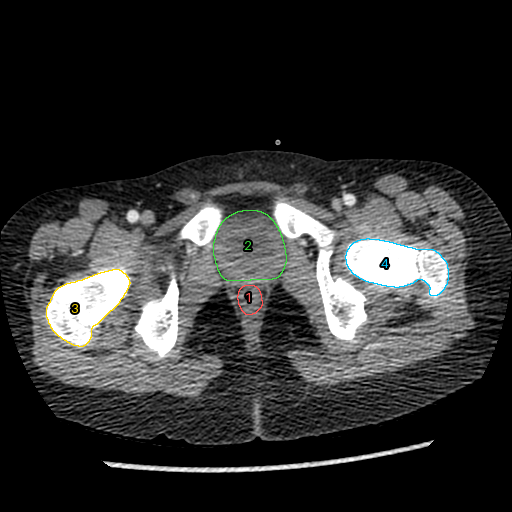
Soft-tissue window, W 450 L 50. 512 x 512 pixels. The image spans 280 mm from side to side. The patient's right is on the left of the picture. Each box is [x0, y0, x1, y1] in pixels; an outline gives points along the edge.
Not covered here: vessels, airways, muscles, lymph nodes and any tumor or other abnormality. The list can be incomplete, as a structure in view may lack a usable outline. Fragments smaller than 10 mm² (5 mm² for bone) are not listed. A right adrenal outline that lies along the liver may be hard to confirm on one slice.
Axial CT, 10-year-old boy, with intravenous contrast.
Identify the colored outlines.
1: rectum
2: urinary bladder
3: right proximal femur
4: left proximal femur
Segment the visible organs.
| Structure | Location |
|---|---|
| Right proximal femur | outline 112,269 119,269 125,273 130,283 119,303 92,327 89,341 83,346 78,346 58,336 50,327 46,317 46,307 54,291 66,283; 11.9 cm² |
| Urinary bladder | outline 242,210 261,211 278,227 286,254 284,268 278,277 226,280 220,275 213,255 215,234 226,217; 13.1 cm² |
| Rectum | [237, 285, 262, 314]; 1.9 cm² |
| Left proximal femur | outline 366,238 389,241 416,249 435,250 447,263 448,280 444,289 437,295 430,295 429,286 421,279 394,287 359,278 348,268 345,255 353,242; 12.0 cm² |
| Other bones | outline 173,281 178,289 178,331 175,343 168,354 161,357 156,351 151,350 146,345 142,337 135,330 135,327 145,306 149,302 159,302 166,294; [182, 207, 220, 245]; outline 279,203 285,203 308,215 332,235 328,244 332,251 328,262 332,279 335,281 341,278 349,282 365,298 363,309 366,318 355,330 351,340 335,336 327,323 316,277 316,266 320,250 323,248 307,232 294,238 283,233 275,216 275,207 |
| Skin surface | outline 250,150 283,150 329,160 426,160 451,166 476,182 509,222 511,239 510,298 491,355 480,376 464,390 402,419 287,443 255,441 234,447 197,447 169,439 134,441 98,433 58,416 40,393 22,359 1,298 1,226 25,203 51,190 136,178 192,158 |